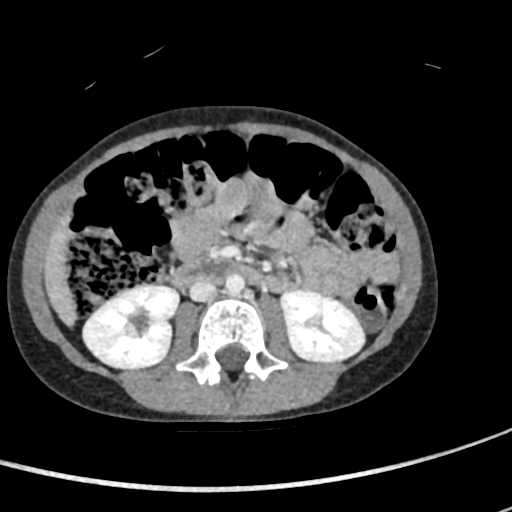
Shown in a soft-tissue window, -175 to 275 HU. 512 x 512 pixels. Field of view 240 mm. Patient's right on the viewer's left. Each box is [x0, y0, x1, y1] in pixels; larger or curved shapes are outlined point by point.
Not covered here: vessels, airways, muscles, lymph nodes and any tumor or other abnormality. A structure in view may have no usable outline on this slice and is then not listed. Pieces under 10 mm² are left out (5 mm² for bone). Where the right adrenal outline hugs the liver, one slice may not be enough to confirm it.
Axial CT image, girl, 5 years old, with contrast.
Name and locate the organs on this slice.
| Structure | Location |
|---|---|
| Liver | outline 64,212 70,213 65,236 65,282 76,307 76,318 71,326 64,322 54,308 44,280 45,258 50,238 56,222; about 4.6 cm² on this slice |
| Large intestine | outline 217,129 243,129 294,137 317,144 342,158 362,176 377,196 393,228 395,248 385,252 350,249 341,245 324,219 325,204 332,189 330,186 317,200 308,197 306,191 297,203 287,204 277,198 274,185 266,177 248,173 225,181 215,190 208,204 170,221 172,245 162,283 148,282 130,287 79,319 78,305 67,280 67,239 73,203 86,175 105,160 131,148; [352, 280, 396, 334]; about 65.4 cm² on this slice |
| Right kidney | outline 142,285 164,286 178,294 177,308 166,321 171,328 171,345 165,357 153,365 137,369 113,367 89,350 83,338 84,325 108,301; about 13.4 cm² on this slice |
| Duodenum | [172, 259, 261, 289]; about 3.8 cm² on this slice |
| Small intestine | outline 250,175 265,179 273,187 275,198 284,205 296,206 304,196 313,201 306,215 312,224 310,237 315,244 338,253 395,252 398,257 395,280 363,278 349,301 308,288 271,291 265,276 282,275 300,284 304,281 297,258 288,251 267,246 259,239 242,240 222,228 218,235 230,243 216,243 206,255 182,261 174,249 173,221 207,208 223,185; about 25.1 cm² on this slice |
| Left kidney | outline 296,290 315,292 345,305 363,329 365,340 362,347 351,357 335,362 311,361 295,354 288,338 281,296 284,292; about 10.2 cm² on this slice |
| Skeleton | outline 228,299 244,302 256,311 262,326 265,349 276,359 285,362 287,364 285,368 272,370 263,380 253,372 247,372 244,366 250,352 239,341 227,343 215,351 214,357 220,366 219,380 216,383 211,385 206,380 201,384 192,371 176,368 177,364 196,353 202,320 208,309 214,303 |
| Outer skin contour | outline 210,105 275,108 300,114 328,127 387,168 407,189 421,211 429,231 437,275 435,320 425,344 412,363 398,377 365,399 334,411 279,421 138,421 91,411 64,399 38,378 20,353 6,306 5,276 14,237 36,197 65,168 127,124 167,110 |